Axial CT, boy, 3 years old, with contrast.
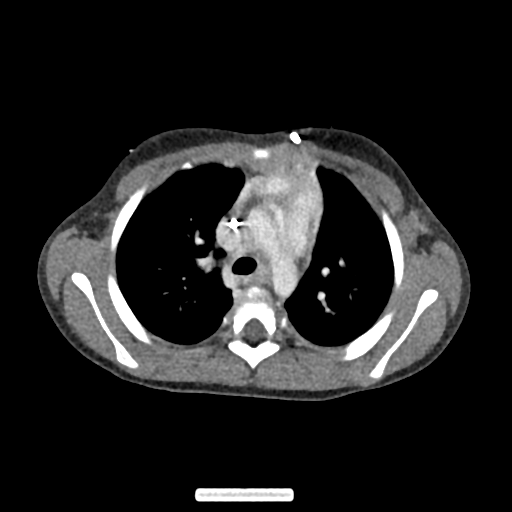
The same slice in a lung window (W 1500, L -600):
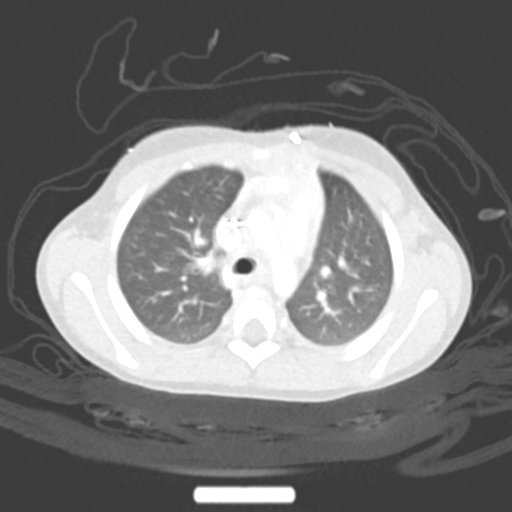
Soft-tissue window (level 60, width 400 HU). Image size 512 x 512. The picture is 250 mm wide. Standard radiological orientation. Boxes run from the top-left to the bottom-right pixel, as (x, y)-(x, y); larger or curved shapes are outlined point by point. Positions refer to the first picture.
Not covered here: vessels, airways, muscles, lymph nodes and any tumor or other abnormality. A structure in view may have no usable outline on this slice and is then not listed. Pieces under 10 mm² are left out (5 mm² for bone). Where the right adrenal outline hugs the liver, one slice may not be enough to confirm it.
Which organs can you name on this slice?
Spinal canal, right lung, left lung and esophagus.
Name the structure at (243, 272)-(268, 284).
Esophagus.
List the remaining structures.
- Spinal canal: (242, 319)-(266, 340)
- Right lung: outline (206, 162) (237, 167) (243, 174) (243, 185) (235, 201) (215, 229) (215, 245) (221, 253) (210, 260) (220, 268) (233, 302) (219, 327) (209, 337) (194, 344) (176, 344) (148, 331) (131, 310) (116, 277) (116, 250) (131, 216) (149, 192) (178, 170)
- Left lung: outline (325, 170) (343, 177) (369, 207) (387, 239) (393, 269) (387, 300) (373, 322) (347, 341) (331, 344) (317, 343) (305, 337) (291, 321) (286, 308) (314, 259) (325, 206) (319, 175) with a hole (340, 255) (346, 260) (346, 270) (337, 265) with a hole (322, 265) (328, 265) (332, 270) (327, 278) (319, 274) with a hole (318, 288) (326, 290) (329, 305) (339, 312) (335, 316) (323, 313) (315, 299)
- Bones: outline (75, 273) (80, 273) (84, 275) (89, 281) (95, 304) (109, 333) (134, 360) (136, 364) (135, 366) (131, 367) (125, 365) (118, 360) (114, 343) (107, 331) (103, 327) (90, 300) (72, 280) (72, 276); outline (110, 278) (114, 280) (126, 304) (143, 329) (147, 337) (145, 341) (139, 339) (129, 330) (116, 311) (108, 290) (108, 281); outline (139, 191) (141, 191) (142, 193) (141, 197) (125, 224) (117, 241) (115, 244) (113, 244) (112, 233) (118, 215) (130, 198); (184, 163)-(190, 167); outline (234, 341) (239, 341) (253, 348) (265, 342) (271, 342) (275, 344) (278, 348) (272, 354) (260, 360) (255, 365) (251, 365) (245, 359) (231, 350) (229, 345); (234, 300)-(275, 333); (248, 288)-(259, 298); (256, 150)-(266, 157); outline (388, 315) (390, 317) (389, 323) (378, 340) (361, 355) (352, 359) (348, 359) (346, 357) (346, 350) (349, 345) (372, 328) (381, 319); outline (427, 290) (434, 290) (437, 294) (436, 298) (421, 312) (406, 336) (393, 350) (387, 359) (382, 373) (379, 376) (374, 377) (371, 374) (372, 371) (384, 355) (404, 333) (414, 317) (420, 297); outline (385, 217) (388, 218) (395, 228) (401, 245) (403, 256) (403, 272) (399, 282) (396, 280) (392, 250) (384, 224)
- Skin surface: outline (196, 126) (245, 133) (323, 126) (360, 134) (383, 148) (453, 237) (467, 265) (469, 299) (463, 318) (447, 346) (426, 367) (404, 379) (321, 401) (164, 391) (127, 381) (85, 357) (62, 334) (44, 304) (38, 285) (38, 262) (44, 245) (58, 225) (98, 191) (137, 144) (167, 130)